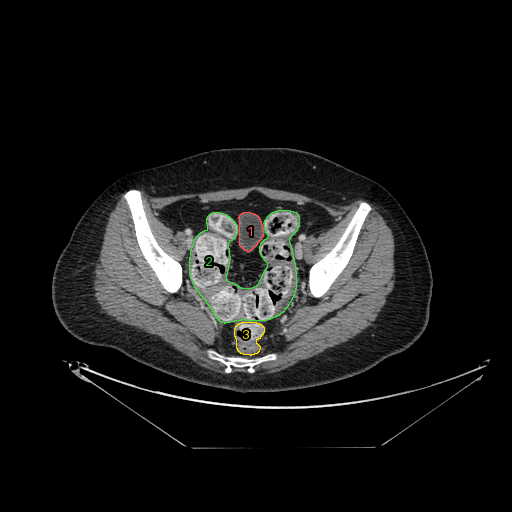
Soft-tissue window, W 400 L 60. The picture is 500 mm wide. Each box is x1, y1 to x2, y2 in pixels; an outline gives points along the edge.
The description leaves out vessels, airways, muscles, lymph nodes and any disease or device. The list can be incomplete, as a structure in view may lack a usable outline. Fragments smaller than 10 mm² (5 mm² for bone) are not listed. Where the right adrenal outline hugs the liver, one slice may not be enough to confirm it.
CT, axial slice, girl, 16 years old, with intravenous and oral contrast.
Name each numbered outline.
1: bladder
2: large bowel
3: rectum
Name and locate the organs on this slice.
- Large bowel: outline [277, 210, 290, 210, 299, 216, 297, 230, 289, 239, 296, 271, 296, 288, 291, 301, 283, 312, 270, 319, 219, 321, 190, 278, 189, 257, 195, 237, 207, 229, 206, 218, 210, 213, 220, 212, 229, 216, 237, 225, 237, 233, 228, 243, 230, 259, 226, 278, 242, 288, 251, 288, 258, 283, 267, 266, 259, 252, 260, 243, 268, 236, 263, 223, 270, 213]
- Bladder: x1=238 y1=212 x2=263 y2=251
- Rectum: x1=234 y1=322 x2=264 y2=355
- Bone: outline [131, 190, 135, 190, 140, 194, 148, 225, 157, 244, 181, 266, 181, 283, 174, 292, 169, 292, 162, 285, 141, 252, 135, 234, 132, 213, 125, 197]; outline [208, 350, 212, 350, 219, 355, 223, 356, 222, 359, 226, 362, 229, 360, 228, 358, 232, 357, 252, 360, 254, 362, 265, 356, 270, 357, 271, 355, 274, 355, 275, 358, 267, 359, 259, 363, 256, 363, 251, 367, 253, 369, 252, 372, 248, 371, 250, 367, 249, 365, 243, 365, 240, 367, 231, 364, 229, 365, 231, 370, 227, 372, 225, 370, 228, 367, 221, 361, 209, 357]; outline [362, 203, 367, 204, 370, 209, 367, 212, 357, 235, 349, 261, 328, 289, 322, 295, 316, 297, 312, 294, 309, 287, 309, 272, 314, 264, 334, 248]
- Body surface (skin): outline [226, 148, 291, 148, 310, 152, 369, 178, 394, 197, 421, 238, 433, 279, 427, 325, 408, 348, 361, 373, 331, 383, 278, 393, 242, 393, 199, 385, 169, 375, 111, 347, 81, 341, 64, 328, 52, 303, 52, 276, 76, 224, 94, 200, 127, 174]